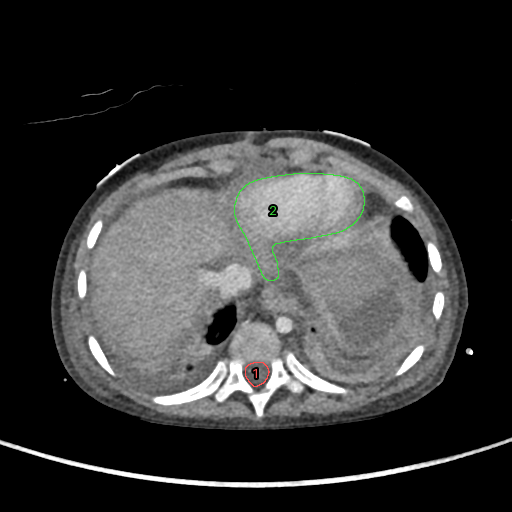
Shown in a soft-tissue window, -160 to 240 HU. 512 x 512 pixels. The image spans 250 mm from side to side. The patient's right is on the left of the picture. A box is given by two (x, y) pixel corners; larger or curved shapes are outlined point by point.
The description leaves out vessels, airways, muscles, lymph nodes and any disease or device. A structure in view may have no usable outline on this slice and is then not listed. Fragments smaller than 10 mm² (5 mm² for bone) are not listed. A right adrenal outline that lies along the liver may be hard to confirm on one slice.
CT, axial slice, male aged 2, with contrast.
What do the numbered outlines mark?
1: spinal canal
2: heart
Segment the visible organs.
- Spinal canal: (245, 362)-(269, 386)
- Right lung: (208, 306)-(235, 342); 1.7 cm²
- Left lung: outline (398, 217) (407, 221) (415, 229) (423, 243) (426, 253) (427, 270) (425, 277) (422, 280) (418, 279) (410, 269) (402, 250) (392, 237) (391, 225) (393, 220); 3.1 cm²
- Heart: outline (293, 173) (323, 173) (351, 178) (363, 191) (363, 210) (357, 220) (342, 231) (276, 243) (272, 251) (277, 261) (278, 277) (267, 280) (261, 274) (236, 221) (234, 204) (239, 191) (249, 182); 19.9 cm²
- Esophagus: (261, 296)-(298, 311); 1.2 cm²
- Liver: outline (180, 189) (233, 193) (232, 218) (253, 263) (234, 256) (222, 256) (200, 265) (195, 276) (206, 291) (186, 328) (164, 351) (149, 357) (136, 357) (115, 342) (96, 320) (90, 296) (92, 258) (104, 234) (127, 208) (150, 196); outline (352, 254) (366, 254) (382, 259) (392, 268) (393, 279) (348, 315) (335, 319) (300, 267) (318, 258); 51.1 cm²
- Bones: (78, 271)-(86, 297); (87, 222)-(101, 247); outline (90, 337) (92, 337) (97, 342) (113, 373) (110, 373) (105, 369) (92, 353) (89, 346); outline (220, 362) (222, 362) (224, 365) (225, 377) (221, 379) (217, 387) (211, 393) (200, 398) (178, 404) (162, 404) (154, 400) (155, 398) (160, 396) (169, 396) (184, 392) (199, 385) (212, 373); outline (232, 362) (239, 362) (241, 364) (241, 374) (251, 388) (251, 391) (246, 392) (241, 389) (235, 389) (220, 401) (217, 399) (216, 395) (227, 382) (230, 375) (230, 364); outline (278, 360) (281, 362) (282, 368) (289, 379) (286, 382) (277, 386) (273, 390) (264, 403) (261, 410) (261, 414) (258, 415) (256, 408) (250, 397) (255, 394) (266, 393) (269, 391) (266, 385) (272, 374) (272, 363); outline (289, 354) (291, 354) (302, 366) (312, 374) (334, 386) (342, 388) (344, 391) (323, 391) (316, 389) (300, 380) (288, 365) (287, 357); (396, 196)-(411, 209); (397, 346)-(423, 374); (428, 244)-(441, 271); (433, 293)-(443, 317)
- Skin surface: outline (236, 130) (321, 130) (343, 140) (371, 146) (408, 172) (429, 195) (446, 222) (459, 253) (467, 285) (467, 307) (457, 353) (443, 378) (426, 395) (392, 413) (349, 423) (293, 429) (204, 429) (154, 423) (121, 413) (91, 397) (70, 376) (52, 332) (52, 283) (66, 233) (86, 199) (121, 165) (142, 152) (183, 138)